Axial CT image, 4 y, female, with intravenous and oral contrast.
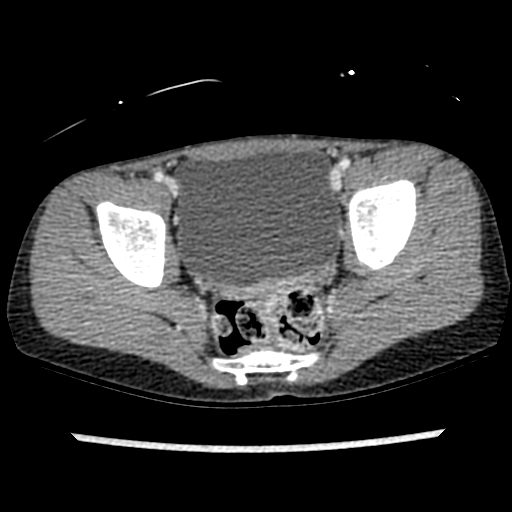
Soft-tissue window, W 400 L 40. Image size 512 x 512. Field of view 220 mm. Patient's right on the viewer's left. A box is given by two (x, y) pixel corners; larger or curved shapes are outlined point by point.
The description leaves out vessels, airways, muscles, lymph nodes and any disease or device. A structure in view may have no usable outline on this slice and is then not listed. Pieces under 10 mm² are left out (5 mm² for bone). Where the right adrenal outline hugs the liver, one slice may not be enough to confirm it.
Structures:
| Structure | Location |
|---|---|
| Urinary bladder | outline (300, 151) (319, 151) (329, 158) (329, 181) (340, 219) (340, 244) (336, 258) (317, 271) (267, 274) (248, 286) (236, 289) (211, 287) (196, 278) (186, 266) (178, 244) (180, 188) (174, 175) (177, 165) (185, 159) (217, 164) (264, 153) |
| Rectum | outline (272, 276) (306, 280) (319, 290) (326, 320) (320, 346) (305, 353) (275, 349) (261, 349) (243, 355) (221, 352) (214, 344) (209, 329) (208, 307) (211, 300) (218, 294) (242, 290) |
| Skeleton | outline (103, 202) (149, 211) (162, 219) (165, 226) (164, 264) (163, 275) (157, 286) (148, 287) (134, 283) (114, 265) (104, 246) (99, 227) (97, 207); outline (267, 350) (282, 352) (293, 356) (315, 354) (317, 358) (311, 364) (297, 368) (295, 370) (296, 377) (293, 380) (287, 378) (292, 372) (291, 370) (253, 371) (244, 374) (246, 379) (244, 384) (239, 384) (237, 382) (234, 373) (220, 370) (213, 364) (215, 359) (235, 360) (253, 352); outline (399, 180) (407, 180) (415, 190) (416, 213) (413, 225) (406, 242) (393, 259) (388, 264) (373, 269) (361, 262) (357, 256) (351, 233) (349, 204) (354, 195) (361, 190) |
| Outer skin contour | outline (260, 134) (405, 139) (435, 146) (464, 162) (488, 195) (510, 262) (510, 303) (493, 341) (469, 357) (374, 389) (332, 397) (249, 403) (199, 402) (155, 395) (46, 363) (30, 356) (19, 346) (7, 314) (8, 289) (27, 226) (42, 200) (56, 185) (68, 176) (93, 166) (199, 142) |